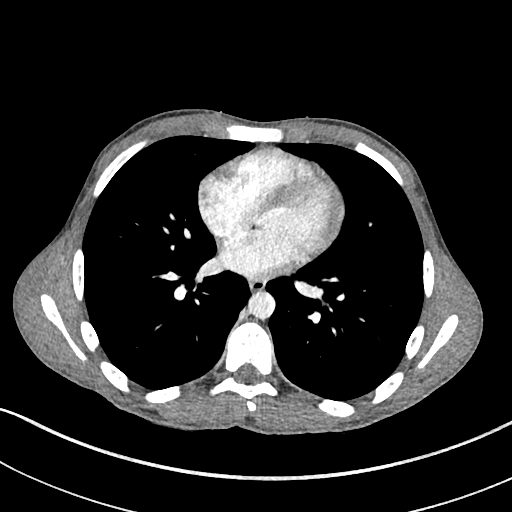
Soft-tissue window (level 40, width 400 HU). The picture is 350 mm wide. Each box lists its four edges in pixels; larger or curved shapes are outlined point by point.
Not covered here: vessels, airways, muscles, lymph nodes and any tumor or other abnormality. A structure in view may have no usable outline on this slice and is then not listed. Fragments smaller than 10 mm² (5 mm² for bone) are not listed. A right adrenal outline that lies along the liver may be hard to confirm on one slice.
Transverse CT slice, male aged 16, contrast given.
Anatomy:
| Structure | Location |
|---|---|
| Right lung | outline (175, 136) (236, 140) (252, 146) (216, 165) (197, 184) (197, 210) (213, 237) (215, 252) (191, 278) (191, 291) (194, 292) (205, 278) (232, 272) (245, 280) (249, 295) (225, 338) (219, 358) (204, 373) (176, 385) (152, 389) (131, 379) (117, 367) (100, 342) (90, 320) (84, 294) (82, 247) (94, 206) (114, 175) (140, 151) with a hole (185, 227) (192, 234) (190, 240) (183, 236) with a hole (170, 269) (182, 276) (179, 281) (152, 277) with a hole (180, 282) (190, 291) (179, 302) (173, 298) (173, 290); about 132.6 cm² on this slice |
| Heart | outline (258, 146) (272, 146) (317, 164) (338, 188) (344, 206) (341, 226) (324, 251) (297, 269) (270, 279) (247, 277) (225, 267) (217, 255) (216, 240) (198, 207) (200, 182) (218, 166); about 67.8 cm² on this slice |
| Spinal canal | left=237, top=364, right=258, bottom=383 |
| Esophagus | left=248, top=281, right=264, bottom=293 |
| Left lung | outline (285, 144) (332, 144) (362, 154) (378, 164) (403, 191) (421, 235) (423, 299) (417, 322) (395, 368) (374, 388) (350, 399) (330, 399) (293, 383) (280, 368) (274, 351) (268, 322) (276, 308) (276, 300) (266, 285) (276, 278) (291, 278) (327, 250) (340, 233) (346, 215) (344, 196) (326, 170) (312, 159) (283, 149) with a hole (333, 275) (338, 278) (337, 282) (321, 281) (322, 277) with a hole (294, 278) (322, 287) (323, 299) (333, 310) (331, 312) (318, 300) (300, 295) (293, 286) with a hole (342, 292) (345, 297) (339, 302) (335, 298) with a hole (314, 310) (322, 314) (317, 324) (307, 318); about 117.2 cm² on this slice |
| Skeleton | outline (43, 294) (49, 296) (53, 300) (63, 325) (70, 338) (85, 356) (84, 360) (78, 357) (61, 330) (45, 314) (41, 304) (41, 296); left=72, top=250, right=83, bottom=299; left=80, top=322, right=98, bottom=350; outline (140, 142) (144, 142) (144, 144) (118, 168) (100, 192) (97, 195) (95, 195) (94, 190) (96, 184) (104, 170) (121, 153); outline (102, 362) (107, 362) (111, 364) (124, 374) (127, 380) (127, 391) (124, 391) (116, 387) (104, 375) (101, 368); left=146, top=386, right=179, bottom=403; outline (227, 378) (232, 378) (236, 383) (247, 386) (254, 386) (263, 382) (267, 382) (276, 391) (276, 393) (274, 395) (260, 393) (256, 394) (251, 398) (245, 398) (237, 392) (227, 389) (217, 393) (212, 393) (212, 390); left=226, top=323, right=272, bottom=374; left=227, top=126, right=281, bottom=141; left=247, top=401, right=255, bottom=410; left=319, top=400, right=353, bottom=416; outline (359, 143) (377, 152) (389, 161) (397, 170) (402, 182) (399, 183) (388, 171) (371, 157) (358, 151) (356, 147); outline (399, 372) (402, 374) (402, 380) (396, 389) (385, 399) (374, 403) (373, 400) (376, 396) (376, 389) (389, 377); left=406, top=326, right=423, bottom=358; outline (454, 314) (457, 317) (458, 321) (452, 334) (447, 341) (433, 354) (423, 367) (418, 367) (418, 364) (430, 349) (445, 321); left=424, top=252, right=434, bottom=296 |
| Outer skin contour | outline (188, 108) (215, 110) (260, 122) (292, 118) (343, 120) (362, 126) (393, 145) (415, 170) (441, 236) (479, 301) (481, 335) (466, 363) (418, 402) (362, 429) (346, 433) (266, 435) (236, 428) (189, 431) (152, 423) (116, 407) (42, 362) (24, 340) (14, 316) (14, 289) (20, 275) (62, 228) (94, 162) (110, 142) (141, 120) |